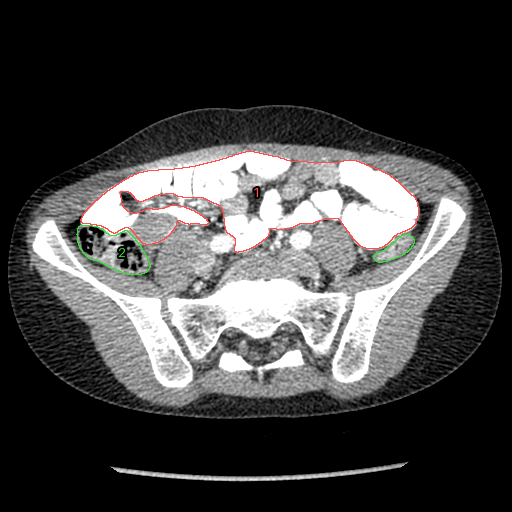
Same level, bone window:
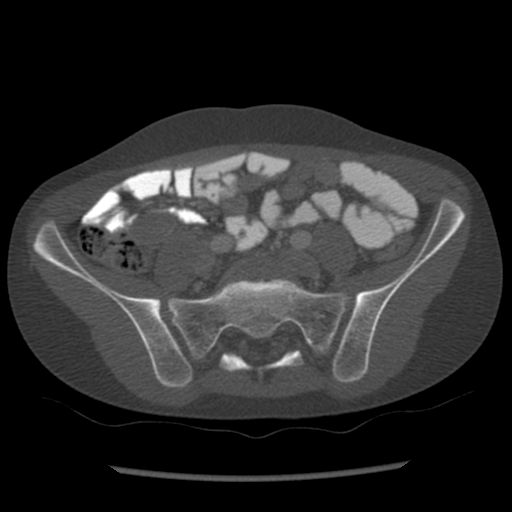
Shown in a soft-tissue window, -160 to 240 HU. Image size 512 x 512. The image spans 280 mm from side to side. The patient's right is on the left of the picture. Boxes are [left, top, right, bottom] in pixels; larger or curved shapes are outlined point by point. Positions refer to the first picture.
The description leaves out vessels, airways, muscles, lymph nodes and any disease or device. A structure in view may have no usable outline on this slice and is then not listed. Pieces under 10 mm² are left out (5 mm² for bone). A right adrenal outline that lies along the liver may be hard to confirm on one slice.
Axial CT, boy aged 12, with intravenous and oral contrast.
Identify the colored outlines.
1: small intestine
2: large intestine
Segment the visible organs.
Large intestine: [76, 225, 150, 274]; outline 403,234 409,234 414,239 413,245 407,252 398,257 382,262 378,262 373,258 374,254 386,248; 9.1 cm²
Small intestine: outline 250,150 291,161 356,160 377,168 393,177 415,197 417,220 411,228 398,233 379,248 360,246 337,218 329,218 290,228 271,228 261,242 238,252 234,251 235,239 225,230 222,209 202,197 166,193 138,201 129,192 121,191 121,203 130,212 173,204 194,210 208,221 206,225 178,220 168,236 152,244 142,243 127,227 113,233 100,225 80,220 95,200 133,174 194,166; 60.6 cm²
Bones: outline 49,220 53,221 80,264 99,282 121,294 157,297 160,300 161,318 195,371 190,387 183,391 166,388 156,378 148,352 135,326 119,305 89,282 59,269 34,250 32,244 36,234; outline 240,279 282,280 292,283 298,290 320,294 342,292 348,296 329,347 324,353 316,351 306,342 297,324 284,321 262,337 254,337 231,325 221,331 211,354 199,358 193,356 182,334 172,323 167,301 172,297 206,298 227,282; [220, 353, 251, 371]; outline 294,350 299,350 301,354 301,359 303,363 300,365 274,368 264,367 280,359 287,352; outline 442,198 455,202 462,209 465,214 463,221 441,248 412,273 387,302 372,339 367,371 352,382 337,380 332,371 332,362 350,319 355,295 366,289 388,284 411,264 428,236
Skin surface: outline 274,104 323,110 374,132 433,150 460,164 473,177 485,198 501,259 499,302 491,326 477,349 441,380 401,399 352,412 303,418 217,420 146,413 101,401 61,380 26,342 9,296 10,240 16,218 28,198 52,177 169,116 200,108 247,108